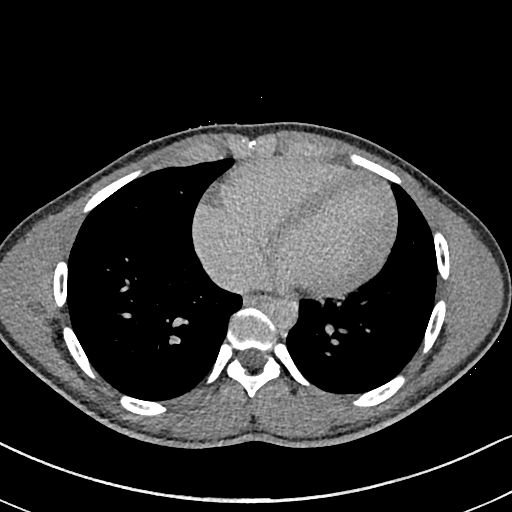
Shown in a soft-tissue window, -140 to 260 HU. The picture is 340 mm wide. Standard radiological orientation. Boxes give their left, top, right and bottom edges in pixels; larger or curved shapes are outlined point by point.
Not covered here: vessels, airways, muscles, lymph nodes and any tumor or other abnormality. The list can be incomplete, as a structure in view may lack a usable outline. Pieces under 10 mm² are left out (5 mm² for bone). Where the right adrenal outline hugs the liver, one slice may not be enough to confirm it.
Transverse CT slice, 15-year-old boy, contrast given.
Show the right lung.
Outline (226, 159) (231, 164) (206, 187) (191, 219) (193, 251) (203, 271) (217, 287) (231, 294) (231, 314) (225, 336) (208, 371) (189, 390) (155, 400) (128, 395) (98, 372) (72, 326) (68, 308) (68, 260) (78, 232) (99, 204) (133, 180) (165, 168) (184, 168) with a hole (125, 277) (130, 281) (131, 287) (125, 292) (120, 292) (119, 289) (125, 284) (123, 280) with a hole (122, 311) (129, 311) (132, 316) (123, 318) (119, 314) with a hole (179, 315) (189, 323) (172, 328) (172, 320) with a hole (172, 334) (181, 341) (171, 346) (167, 340); 121.9 cm².
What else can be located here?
Heart: outline (272, 156) (293, 156) (354, 167) (379, 176) (389, 185) (397, 210) (395, 236) (385, 260) (370, 278) (332, 297) (283, 294) (262, 289) (236, 292) (220, 286) (211, 278) (200, 262) (193, 242) (192, 229) (198, 205) (206, 191) (227, 172) (244, 163); 104.5 cm²
Spinal canal: left=241, top=348, right=264, bottom=369
Esophagus: left=243, top=293, right=274, bottom=316; 2.1 cm²
Left lung: outline (394, 185) (413, 201) (431, 233) (436, 268) (431, 312) (415, 352) (388, 381) (356, 393) (327, 391) (304, 376) (288, 350) (286, 339) (300, 317) (303, 302) (321, 308) (329, 304) (339, 311) (353, 294) (366, 287) (382, 270) (398, 235) with a hole (329, 321) (336, 327) (345, 327) (349, 333) (336, 334) (340, 343) (331, 345) (332, 355) (326, 356) (323, 353) (329, 339) (323, 327); 64.7 cm²
Bones: left=53, top=262, right=67, bottom=306; outline (65, 328) (69, 328) (73, 332) (87, 358) (89, 368) (94, 376) (93, 377) (88, 375) (80, 367) (71, 354) (64, 339) (63, 333); outline (138, 171) (139, 173) (134, 178) (119, 187) (92, 208) (87, 211) (84, 211) (84, 208) (88, 201) (101, 189) (124, 176); left=121, top=396, right=165, bottom=415; outline (224, 344) (227, 344) (231, 348) (231, 355) (217, 377) (209, 382) (208, 379) (214, 369) (220, 349); outline (269, 358) (272, 358) (279, 366) (279, 373) (276, 377) (268, 380) (260, 386) (251, 397) (248, 394) (247, 390) (237, 380) (228, 374) (228, 366) (234, 360) (237, 360) (243, 368) (244, 373) (246, 375) (259, 375) (264, 370) (264, 366); outline (229, 331) (240, 342) (247, 339) (253, 339) (262, 343) (269, 342) (271, 346) (265, 350) (256, 347) (249, 347) (245, 349) (236, 348) (232, 346) (232, 343) (228, 339); outline (247, 308) (254, 308) (260, 311) (268, 318) (274, 328) (272, 330) (266, 322) (253, 315) (237, 315) (238, 312); outline (278, 344) (282, 344) (285, 347) (293, 364) (308, 383) (307, 385) (297, 381) (283, 362) (276, 355) (274, 347); outline (353, 155) (359, 156) (380, 165) (394, 173) (400, 179) (400, 181) (392, 181) (355, 163) (351, 157); outline (398, 377) (403, 378) (403, 383) (392, 395) (383, 401) (372, 406) (359, 406) (354, 403) (364, 394); outline (440, 301) (442, 301) (445, 305) (444, 319) (433, 343) (430, 348) (425, 352) (424, 346) (426, 329) (432, 312) (435, 306); left=434, top=233, right=450, bottom=278
Skin surface: outline (269, 122) (315, 124) (374, 142) (433, 180) (474, 214) (490, 232) (510, 266) (510, 315) (490, 347) (457, 380) (402, 419) (346, 443) (326, 447) (283, 447) (247, 440) (223, 447) (182, 449) (133, 439) (107, 427) (50, 387) (1, 343) (0, 243) (25, 218) (114, 160) (157, 138) (200, 126)